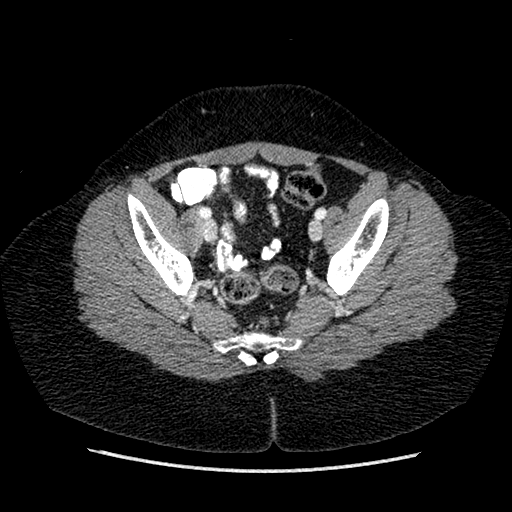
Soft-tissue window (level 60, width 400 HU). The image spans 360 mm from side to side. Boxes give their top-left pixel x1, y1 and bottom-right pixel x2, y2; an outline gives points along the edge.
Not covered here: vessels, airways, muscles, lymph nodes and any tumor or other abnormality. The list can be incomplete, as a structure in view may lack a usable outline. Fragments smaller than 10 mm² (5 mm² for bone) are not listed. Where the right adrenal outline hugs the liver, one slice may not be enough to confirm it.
Transverse CT slice, 13 y, boy, IV and oral contrast given.
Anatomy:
Small bowel: outline [221, 166, 226, 166, 231, 170, 231, 190, 239, 196, 246, 205, 247, 214, 241, 225, 233, 214, 232, 202, 225, 193, 221, 192, 221, 187, 219, 185, 206, 199, 190, 205, 185, 202, 178, 181, 178, 174, 186, 168, 210, 168, 216, 172]; outline [228, 220, 232, 222, 233, 230, 237, 237, 236, 241, 232, 245, 232, 253, 234, 256, 237, 254, 241, 254, 241, 256, 247, 260, 247, 265, 240, 270, 228, 269, 222, 273, 218, 269, 217, 265, 216, 246, 221, 237, 219, 229]; outline [249, 163, 266, 166, 276, 170, 278, 174, 278, 185, 272, 197, 268, 198, 266, 196, 269, 191, 266, 183, 261, 178, 256, 176, 250, 176, 245, 172, 243, 167]; x1=261 y1=238 x2=281 y2=260; x1=266 y1=203 x2=280 y2=227. The large bowel is at x1=171 y1=181 x2=182 y2=202; x1=244 y1=269 x2=254 y2=274; x1=260 y1=263 x2=299 y2=294; x1=280 y1=164 x2=327 y2=210. The rectum is at x1=219 y1=272 x2=259 y2=305; x1=259 y1=316 x2=269 y2=327. The bone is at outline [129, 194, 142, 203, 161, 236, 189, 260, 193, 278, 186, 295, 179, 295, 173, 292, 141, 250, 133, 230, 128, 208]; x1=214 y1=341 x2=236 y2=352; outline [255, 333, 264, 334, 271, 338, 284, 338, 285, 340, 283, 342, 276, 342, 282, 347, 293, 346, 296, 343, 296, 340, 300, 340, 301, 342, 295, 349, 290, 350, 275, 346, 267, 347, 273, 344, 275, 342, 274, 341, 271, 341, 269, 343, 256, 341, 252, 343, 249, 347, 246, 347, 244, 345, 239, 345, 241, 342, 238, 340, 230, 340, 231, 338, 237, 336, 242, 337, 245, 334, 250, 335]; x1=238 y1=352 x2=256 y2=365; x1=264 y1=351 x2=278 y2=363; outline [379, 199, 385, 200, 388, 207, 387, 230, 383, 241, 352, 286, 344, 294, 339, 295, 327, 282, 331, 257, 344, 246, 357, 229, 367, 209]. Body surface (skin): outline [276, 83, 305, 86, 335, 100, 443, 184, 488, 202, 510, 221, 510, 294, 491, 354, 469, 395, 435, 421, 410, 433, 371, 445, 320, 453, 292, 453, 277, 447, 259, 453, 239, 454, 183, 451, 115, 435, 53, 409, 32, 379, 12, 332, 1, 294, 1, 250, 35, 217, 77, 192, 101, 162, 178, 101, 210, 88].